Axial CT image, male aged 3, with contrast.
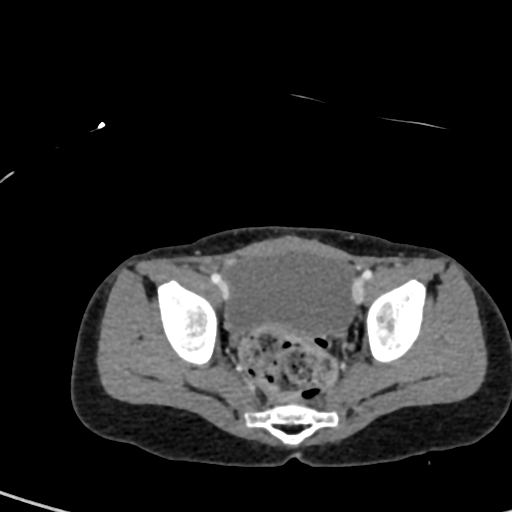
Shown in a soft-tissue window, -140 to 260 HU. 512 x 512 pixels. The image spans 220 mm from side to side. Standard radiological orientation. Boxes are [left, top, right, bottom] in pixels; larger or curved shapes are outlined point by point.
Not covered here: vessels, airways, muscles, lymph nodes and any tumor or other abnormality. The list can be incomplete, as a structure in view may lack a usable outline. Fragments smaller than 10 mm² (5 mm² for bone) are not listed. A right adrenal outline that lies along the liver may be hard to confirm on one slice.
Anatomy:
| Structure | Location |
|---|---|
| Urinary bladder | outline 287,250 316,252 352,267 354,310 349,323 342,330 331,333 299,335 278,326 233,333 225,320 230,288 224,268 242,258 |
| Rectum | outline 267,328 282,329 297,337 324,336 329,340 331,345 326,351 338,361 339,369 334,383 322,396 308,403 273,402 246,372 239,358 240,342 246,335 |
| Bones | outline 172,280 203,298 215,315 216,333 213,349 209,359 204,363 190,362 181,357 173,348 164,330 158,288; outline 289,405 301,406 318,413 334,412 337,416 337,423 333,426 325,425 319,427 297,443 284,442 265,427 254,425 249,426 247,424 245,415 250,410 265,412 277,407 with a hole 287,421 293,421 295,423 311,423 312,426 297,435 287,435 274,429 270,425 272,423 284,423; outline 410,280 419,282 425,289 418,334 400,356 389,361 380,361 374,357 370,348 367,329 368,313 379,297 |
| Skin surface | outline 252,226 307,226 358,232 424,246 456,260 485,288 510,322 510,414 484,437 463,447 385,464 345,468 301,464 234,468 178,462 112,441 89,429 74,409 71,369 82,316 102,281 125,260 142,252 |